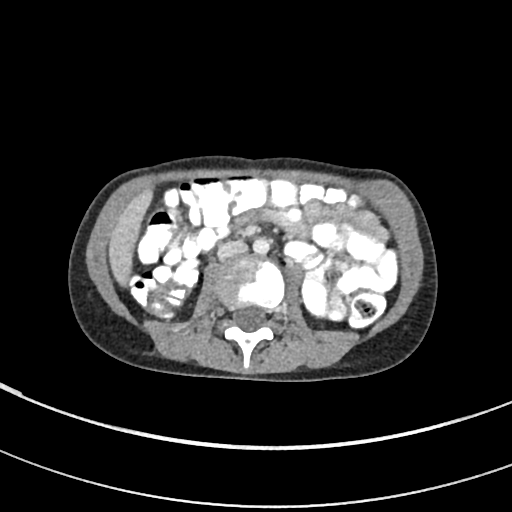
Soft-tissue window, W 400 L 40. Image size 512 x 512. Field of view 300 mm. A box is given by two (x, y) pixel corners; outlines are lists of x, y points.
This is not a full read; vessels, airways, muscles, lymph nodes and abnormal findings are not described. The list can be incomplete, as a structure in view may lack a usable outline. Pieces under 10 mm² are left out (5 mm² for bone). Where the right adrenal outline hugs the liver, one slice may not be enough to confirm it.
Axial CT image, 9-year-old female, contrast given.
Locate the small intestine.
Outline (312, 199) (329, 206) (342, 203) (352, 208) (370, 209) (391, 235) (387, 247) (397, 250) (395, 285) (386, 292) (370, 289) (353, 291) (347, 300) (345, 321) (317, 317) (307, 310) (301, 296) (304, 270) (283, 253) (285, 235) (277, 225) (271, 222) (246, 225) (218, 241) (206, 253) (202, 253) (197, 243) (201, 229) (230, 226) (245, 212) (259, 208) (284, 210) (303, 207).
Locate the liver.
Outline (148, 188) (152, 190) (151, 199) (142, 219) (133, 250) (129, 281) (127, 286) (123, 287) (115, 278) (110, 266) (108, 251) (110, 236) (116, 222) (129, 203) (138, 194).
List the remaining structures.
- Large intestine: outline (244, 174) (346, 188) (359, 193) (365, 204) (361, 207) (343, 202) (331, 205) (315, 197) (302, 206) (255, 207) (238, 214) (228, 225) (200, 228) (195, 237) (200, 249) (200, 266) (192, 291) (171, 319) (146, 312) (131, 295) (129, 286) (140, 236) (156, 203) (179, 180); (348, 291)-(386, 328)
- Skeleton: outline (233, 326) (238, 327) (242, 331) (248, 333) (254, 332) (262, 327) (268, 327) (272, 332) (273, 337) (271, 339) (261, 339) (253, 347) (249, 356) (249, 364) (247, 367) (244, 366) (244, 355) (239, 344) (234, 339) (228, 339) (225, 336) (224, 332) (229, 327); (238, 264)-(283, 308)
- Outer skin contour: outline (205, 155) (307, 158) (383, 170) (406, 185) (427, 221) (437, 267) (435, 307) (418, 346) (396, 365) (370, 375) (321, 381) (259, 381) (143, 369) (120, 361) (95, 345) (76, 319) (68, 288) (70, 252) (88, 207) (106, 184) (124, 172) (169, 160)